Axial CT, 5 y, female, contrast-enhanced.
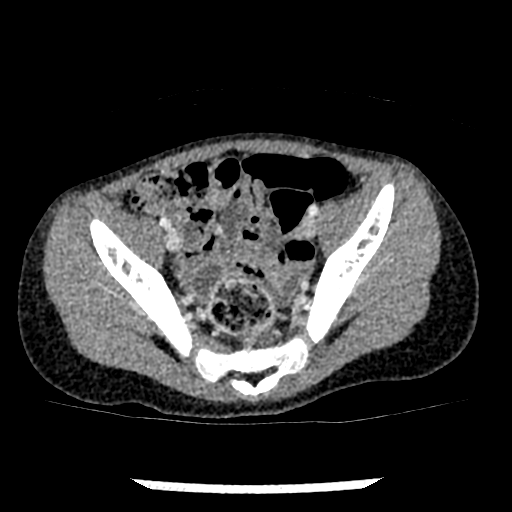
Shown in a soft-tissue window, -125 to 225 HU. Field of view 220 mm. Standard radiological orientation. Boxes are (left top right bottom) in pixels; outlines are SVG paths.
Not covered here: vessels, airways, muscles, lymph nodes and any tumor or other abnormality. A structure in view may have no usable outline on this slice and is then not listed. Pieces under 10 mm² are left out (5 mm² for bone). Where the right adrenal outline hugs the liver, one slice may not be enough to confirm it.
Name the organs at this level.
Large intestine, small intestine and rectum.
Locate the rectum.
Outline M231 278L254 280L262 285L271 296L273 318L269 327L263 332L251 336H231L218 330L210 321L207 310L210 292L216 284Z.
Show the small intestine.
Outline M231 156L237 158L239 171L244 177L260 184L279 236L308 239L317 246L315 268L282 309L276 307L270 291L253 277L233 275L216 281L210 287L203 306L197 305L194 297L184 292L180 285L176 255L200 246L210 232L215 218L210 195L212 164Z.
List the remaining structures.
Large intestine: outline M197 160L207 162L210 168L208 196L213 208V218L202 241L193 247L185 248L180 242L175 226L167 217L132 208L128 197L134 183L143 176L175 170Z; outline M264 152L304 157L334 156L347 171V188L336 197L312 203L301 223L291 233L283 236L278 230L264 187L240 169L239 164L243 158Z
Bones: outline M95 219L102 222L128 249L161 275L191 338V347L187 355L179 351L108 271L91 236L90 224Z; outline M295 338L301 339L306 345L307 355L303 366L292 373L282 375L273 387L255 395L243 394L232 385V382L234 380L244 381L255 387L263 379L276 373L279 368L278 365H270L254 371L228 369L214 381H211L202 375L196 364V357L201 349H206L215 354L229 355L243 350L249 352L279 348Z; outline M387 184L392 185L394 197L386 232L326 332L315 342L306 327L315 289L325 263L329 256L355 233L378 194Z
Skin surface: outline M234 133L287 134L376 150L398 156L420 170L455 213L475 260L479 309L473 332L461 352L440 369L421 377L357 385L293 411L262 417L204 419L174 416L136 406L97 405L70 397L50 384L33 366L24 349L17 314L24 253L45 211L56 198L77 184L175 146Z